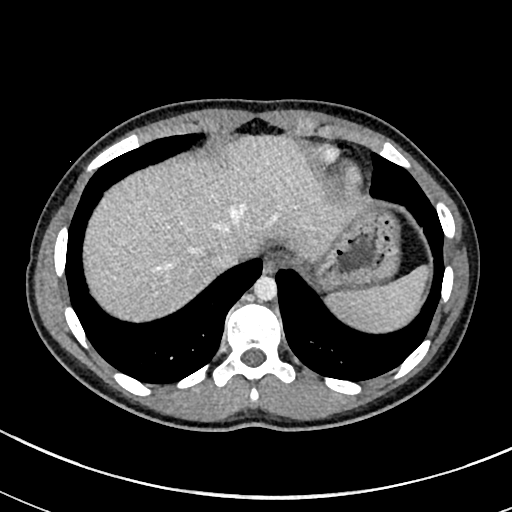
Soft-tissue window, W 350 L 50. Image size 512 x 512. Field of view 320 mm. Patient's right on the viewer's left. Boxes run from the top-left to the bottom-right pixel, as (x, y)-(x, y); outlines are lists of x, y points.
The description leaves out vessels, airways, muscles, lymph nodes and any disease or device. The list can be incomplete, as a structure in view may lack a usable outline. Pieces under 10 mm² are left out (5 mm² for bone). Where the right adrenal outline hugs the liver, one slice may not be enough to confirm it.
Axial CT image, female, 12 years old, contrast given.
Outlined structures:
[{"structure": "right lung", "location": ["outline (187, 134) (195, 138) (181, 150) (130, 171) (101, 192) (85, 222) (81, 240) (81, 271) (87, 293) (110, 318) (128, 324) (148, 324) (175, 314) (236, 266) (259, 260) (261, 272) (227, 310) (219, 344) (211, 358) (180, 379) (153, 383) (137, 379) (115, 367) (88, 338) (72, 304) (66, 276) (68, 232) (84, 190) (105, 164) (155, 140)"], "area": "52.3 cm²"},
{"structure": "liver", "location": ["outline (254, 135) (294, 138) (318, 181) (331, 196) (342, 202) (364, 199) (369, 206) (348, 222) (315, 261) (306, 260) (283, 244) (269, 243) (220, 272) (186, 303) (166, 315) (131, 321) (105, 310) (89, 288) (82, 255) (88, 222) (102, 197) (124, 178) (149, 166) (185, 153) (220, 149) (240, 138)"], "area": "121.9 cm²"},
{"structure": "spinal canal", "location": ["(242, 348)-(264, 366)"]},
{"structure": "esophagus", "location": ["(263, 247)-(302, 274)"], "area": "2.7 cm²"},
{"structure": "left lung", "location": ["outline (375, 154) (402, 168) (416, 182) (437, 215) (443, 233) (441, 288) (421, 342) (400, 363) (366, 379) (339, 379) (315, 371) (292, 350) (284, 330) (276, 275) (281, 270) (293, 271) (340, 324) (362, 334) (393, 334) (417, 318) (432, 291) (434, 254) (424, 227) (406, 206) (371, 193) (372, 157)"], "area": "42.9 cm²"},
{"structure": "heart", "location": ["(307, 141)-(365, 200)"], "area": "9.4 cm²"},
{"structure": "stomach", "location": ["outline (375, 207) (390, 210) (399, 220) (401, 258) (396, 273) (385, 281) (363, 287) (318, 289) (310, 273) (313, 267) (356, 217)"], "area": "20.6 cm²"},
{"structure": "spleen", "location": ["outline (422, 265) (428, 267) (428, 276) (419, 304) (411, 318) (404, 325) (393, 330) (371, 333) (356, 329) (336, 317) (324, 302) (328, 294) (387, 284)"], "area": "15.9 cm²"},
{"structure": "bones", "location": ["(54, 228)-(67, 275)", "outline (67, 308) (72, 309) (79, 321) (84, 333) (86, 347) (80, 343) (66, 321) (65, 310)", "outline (132, 135) (134, 135) (137, 138) (138, 145) (136, 147) (117, 155) (97, 167) (90, 170) (88, 169) (92, 161) (102, 152) (114, 144)", "outline (118, 373) (138, 381) (149, 390) (149, 393) (147, 395) (138, 395) (128, 391) (122, 387) (114, 377)", "outline (205, 366) (207, 367) (204, 372) (204, 377) (202, 380) (192, 386) (185, 388) (178, 387) (180, 381)", "outline (248, 304) (263, 306) (276, 317) (280, 325) (277, 355) (281, 362) (292, 367) (295, 375) (291, 381) (285, 382) (272, 373) (265, 373) (259, 378) (251, 379) (236, 373) (222, 386) (216, 385) (214, 371) (233, 350) (227, 339) (227, 319) (236, 310) with a hole (250, 347) (258, 347) (267, 356) (266, 360) (257, 367) (249, 367) (240, 361) (240, 355)", "(250, 389)-(258, 399)", "(326, 378)-(360, 394)", "outline (387, 142) (403, 156) (408, 162) (408, 166) (400, 165) (383, 156) (380, 153) (384, 147) (384, 144)", "outline (427, 340) (429, 341) (429, 345) (424, 356) (408, 372) (402, 376) (396, 377) (395, 376) (400, 370) (404, 361) (423, 342)", "(436, 203)-(454, 237)", "(442, 267)-(453, 301)"]},
{"structure": "skin surface", "location": ["outline (205, 98) (296, 98) (334, 102) (363, 110) (402, 133) (457, 190) (477, 236) (477, 294) (469, 323) (455, 353) (441, 372) (419, 392) (366, 419) (325, 429) (280, 431) (246, 427) (229, 431) (193, 431) (144, 419) (109, 402) (74, 377) (46, 347) (28, 310) (26, 270) (36, 224) (53, 190) (69, 168) (98, 139) (122, 122) (158, 106)"]}]